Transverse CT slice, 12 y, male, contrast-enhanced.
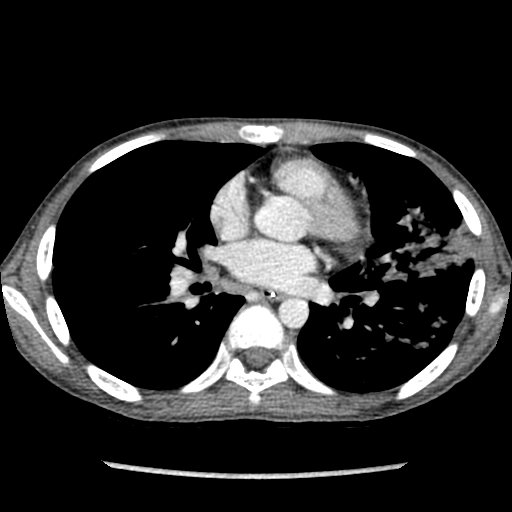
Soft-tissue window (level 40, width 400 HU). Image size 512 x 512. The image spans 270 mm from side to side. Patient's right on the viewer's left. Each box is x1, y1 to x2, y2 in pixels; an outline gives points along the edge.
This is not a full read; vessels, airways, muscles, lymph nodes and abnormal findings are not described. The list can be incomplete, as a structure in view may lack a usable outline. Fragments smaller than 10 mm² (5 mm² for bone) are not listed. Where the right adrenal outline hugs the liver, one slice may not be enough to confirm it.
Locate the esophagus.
At x1=260 y1=287 x2=279 y2=301.
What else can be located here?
Right lung: outline [165, 141, 248, 144, 264, 151, 236, 171, 215, 192, 207, 217, 216, 241, 205, 241, 195, 247, 199, 269, 174, 261, 169, 270, 167, 294, 162, 299, 136, 306, 182, 304, 184, 310, 192, 310, 208, 295, 228, 294, 243, 298, 207, 366, 186, 383, 168, 389, 152, 389, 113, 375, 80, 350, 70, 334, 54, 292, 52, 275, 56, 266, 52, 260, 60, 217, 86, 180, 97, 170, 137, 148] with a hole [190, 220, 192, 224, 186, 233, 190, 258, 176, 258, 170, 251, 175, 235] with a hole [178, 333, 180, 338, 170, 350, 169, 342]; x1=191 y1=283 x2=210 y2=293; area 91.3 cm²
Heart: outline [279, 154, 303, 154, 339, 166, 358, 179, 367, 197, 369, 230, 363, 250, 351, 264, 316, 282, 282, 286, 247, 277, 224, 256, 211, 222, 211, 206, 219, 190, 250, 164]; area 46.6 cm²
Vertebral canal: x1=246 y1=347 x2=269 y2=367
Left lung: outline [469, 261, 473, 270, 461, 318, 447, 344, 408, 379, 386, 389, 349, 391, 323, 381, 302, 358, 298, 350, 298, 336, 310, 316, 311, 303, 325, 308, 339, 307, 342, 299, 357, 296, 359, 306, 363, 304, 372, 308, 381, 297, 377, 289, 337, 291, 331, 286, 330, 279, 339, 272, 356, 264, 360, 267, 357, 274, 367, 280, 369, 272, 384, 265, 386, 267, 379, 277, 384, 284, 395, 280, 406, 284, 411, 273, 417, 280, 433, 278, 451, 266, 462, 268] with a hole [420, 300, 430, 305, 422, 314, 417, 310] with a hole [350, 307, 355, 308, 354, 326, 341, 332, 335, 322, 346, 315] with a hole [439, 313, 449, 323, 430, 330, 427, 326] with a hole [384, 330, 408, 337, 413, 342, 425, 339, 430, 346, 425, 350, 415, 350, 396, 340, 385, 344] with a hole [371, 346, 378, 348, 372, 356, 357, 362, 354, 360, 357, 355, 367, 355]; outline [338, 142, 366, 144, 420, 162, 447, 189, 461, 216, 459, 222, 446, 233, 441, 233, 426, 217, 421, 205, 408, 205, 396, 223, 410, 234, 415, 226, 417, 238, 401, 242, 380, 255, 368, 256, 377, 240, 372, 233, 372, 210, 366, 184, 353, 171, 317, 157, 312, 150, 317, 144]; x1=397 y1=256 x2=407 y2=270; area 59.0 cm²
Bone: outline [4, 286, 14, 289, 23, 296, 42, 331, 60, 352, 67, 358, 67, 361, 61, 361, 32, 323, 10, 305, 4, 295]; x1=36 y1=227 x2=54 y2=279; outline [48, 298, 51, 298, 55, 301, 63, 317, 68, 332, 68, 340, 66, 343, 63, 343, 59, 339, 50, 323, 46, 309]; outline [90, 366, 98, 368, 129, 384, 136, 390, 140, 398, 132, 401, 120, 399, 108, 393, 91, 378, 88, 372, 88, 368]; outline [144, 136, 154, 136, 158, 138, 135, 147, 100, 167, 91, 170, 92, 165, 101, 156, 110, 150, 126, 142]; outline [222, 344, 229, 356, 229, 361, 237, 359, 246, 374, 252, 371, 264, 374, 276, 360, 283, 364, 284, 354, 292, 345, 303, 368, 316, 381, 329, 389, 331, 393, 310, 389, 288, 373, 284, 380, 259, 391, 257, 393, 259, 399, 255, 402, 250, 399, 252, 393, 247, 388, 226, 377, 228, 366, 216, 380, 202, 389, 183, 391, 186, 386, 204, 373, 215, 361]; x1=230 y1=306 x2=282 y2=347; x1=240 y1=126 x2=281 y2=142; outline [367, 135, 378, 136, 394, 141, 409, 148, 414, 153, 414, 155, 399, 153, 371, 143, 366, 140, 365, 138]; outline [452, 345, 456, 347, 453, 357, 445, 368, 435, 378, 411, 395, 399, 397, 400, 391, 406, 383]; outline [456, 190, 467, 199, 475, 210, 481, 227, 479, 234, 474, 233, 466, 223, 462, 212, 454, 198, 454, 192]; x1=466 y1=270 x2=485 y2=315
Body surface (skin): outline [194, 117, 310, 118, 367, 125, 405, 136, 452, 165, 482, 198, 510, 246, 510, 301, 497, 339, 486, 358, 439, 397, 396, 415, 360, 422, 141, 421, 73, 397, 42, 376, 20, 352, 1, 302, 1, 258, 51, 189, 92, 149, 142, 126]